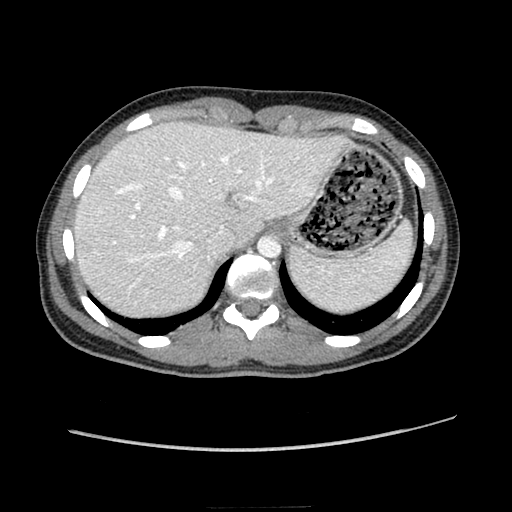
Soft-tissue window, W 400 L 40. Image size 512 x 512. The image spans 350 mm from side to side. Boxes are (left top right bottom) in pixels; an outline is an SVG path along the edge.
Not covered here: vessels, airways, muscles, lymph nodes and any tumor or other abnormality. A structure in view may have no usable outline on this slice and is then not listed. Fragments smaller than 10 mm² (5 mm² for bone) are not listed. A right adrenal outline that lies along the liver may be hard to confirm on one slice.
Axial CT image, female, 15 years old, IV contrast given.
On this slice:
- Spinal canal: (241 297 260 315)
- Right lung: outline M226 263L228 267L225 272L223 286L220 289L219 294L213 304L202 313L190 319L185 318L179 323L177 321H174L171 328L164 333H141L134 330L130 323L127 324V321L130 320H161L164 318H171L173 316L185 314L197 308L206 299L216 273L220 269V267Z
- Left lung: outline M282 267L285 269L291 285L298 294L308 304L318 310L321 316L323 313L339 318L367 310L387 298L401 284L411 268L417 269V276L401 302L378 323L353 333H333L313 323L308 316L306 318L301 315L288 302L280 278Z
- Esophagus: (267 219 293 235)
- Liver: outline M176 122L283 137L344 136L353 143L334 159L303 208L268 219L246 243L216 259L207 287L197 303L165 316L124 315L99 300L82 277L74 235L76 210L90 176L112 147L147 128Z
- Spleen: outline M406 218L412 230L409 260L397 282L372 303L348 312L330 311L310 301L295 284L289 266L290 246H298L322 258L354 257L378 245Z
- Stomach: outline M351 144L369 148L391 165L401 184V206L389 231L370 247L349 256H323L291 237L295 216L314 200L326 174Z
- Bones: (62 229 74 259); (73 165 90 196); outline M82 296L88 298L103 314L108 324L106 326L96 320L86 310L81 300Z; outline M143 114L149 115L152 121L151 123L137 129L128 130V125Z; (138 336 169 348); outline M232 304H234V307L245 319L249 320L258 319L273 304L277 308L278 318L275 321L260 328L254 337L252 339H249L246 333L238 325L226 321L223 317L225 309Z; outline M248 253L261 256L270 264L271 269L268 271L263 269L260 271L258 270L251 272L250 274L243 276L241 280L238 278L236 280L235 285L231 287L227 280L230 268L236 259Z; (241 288 271 298); (325 336 359 347); (352 118 376 133); outline M419 283H421L422 288L418 298L403 315L398 317L397 315L399 313L403 301L412 289Z; outline M406 157L413 160L422 171L425 181L423 187H420L411 178L405 168L404 159Z; (424 213 434 244)
- Skin surface: outline M182 86L344 94L386 112L423 145L438 166L453 202L459 231V256L447 301L436 321L418 341L387 359L312 377H184L110 361L86 353L60 336L45 313L40 295L36 232L46 198L70 156L102 122L142 96Z